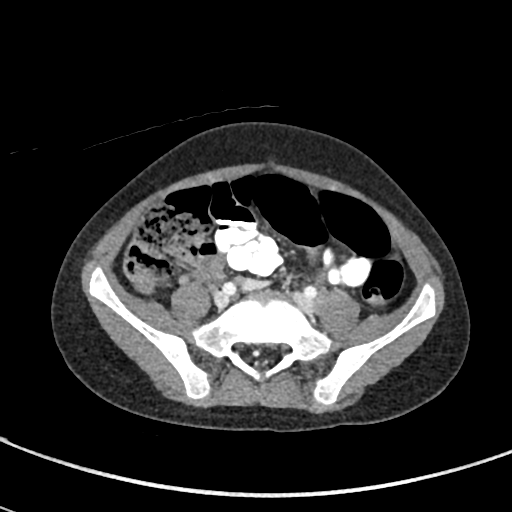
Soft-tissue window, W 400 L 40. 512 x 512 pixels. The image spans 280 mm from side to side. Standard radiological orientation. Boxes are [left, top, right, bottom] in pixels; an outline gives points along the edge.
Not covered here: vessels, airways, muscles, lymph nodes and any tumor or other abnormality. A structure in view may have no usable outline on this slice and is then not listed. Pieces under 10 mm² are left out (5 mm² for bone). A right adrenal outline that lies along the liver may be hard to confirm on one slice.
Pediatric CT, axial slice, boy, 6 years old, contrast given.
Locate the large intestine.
Outline 203,183 208,184 212,191 208,206 214,222 212,233 163,243 161,249 180,269 179,278 164,291 153,294 137,291 122,269 124,251 133,236 134,225 148,207 162,196; outline 263,172 284,174 305,183 320,209 319,195 323,190 344,194 371,207 385,224 391,239 389,251 380,257 397,258 405,269 399,296 392,303 380,307 366,302 361,288 372,262 378,258 359,255 335,238 329,229 329,240 319,257 319,264 311,267 306,250 276,232 254,204 254,182.
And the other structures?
- Small intestine: outline 246,174 255,175 250,200 258,220 257,231 277,244 283,262 267,276 235,270 226,263 223,269 226,277 195,279 163,246 211,236 215,230 215,220 209,209 213,196 212,183; [240, 277, 272, 291]; outline 328,246 332,247 338,256 340,254 349,255 354,253 357,256 371,260 367,275 358,286 345,287 328,282 326,270 322,264 323,254
- Skeleton: outline 96,268 101,270 112,291 131,314 155,330 177,336 184,342 191,362 206,374 209,388 205,395 198,398 190,397 186,392 184,381 179,372 156,345 107,304 90,293 89,283; outline 248,300 254,300 263,306 277,300 298,309 309,325 330,341 327,350 310,359 295,359 288,366 266,375 293,348 283,342 234,342 230,350 259,375 256,378 237,366 227,355 219,357 196,343 193,332 213,322 232,306; outline 426,284 434,293 434,314 373,352 345,381 334,401 327,404 319,401 314,394 317,383 332,371 339,355 348,348 372,342 393,330 410,312
- Outer skin contour: outline 248,120 308,128 359,149 399,185 443,240 461,279 470,333 459,370 430,401 394,419 369,425 295,433 208,430 167,424 116,407 86,387 64,361 52,330 52,293 62,261 82,227 127,182 183,140 214,126